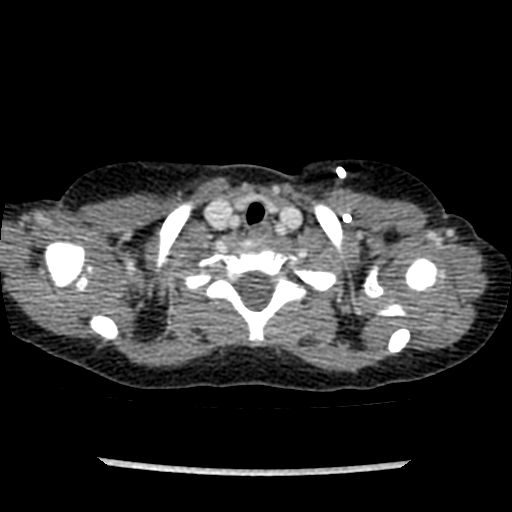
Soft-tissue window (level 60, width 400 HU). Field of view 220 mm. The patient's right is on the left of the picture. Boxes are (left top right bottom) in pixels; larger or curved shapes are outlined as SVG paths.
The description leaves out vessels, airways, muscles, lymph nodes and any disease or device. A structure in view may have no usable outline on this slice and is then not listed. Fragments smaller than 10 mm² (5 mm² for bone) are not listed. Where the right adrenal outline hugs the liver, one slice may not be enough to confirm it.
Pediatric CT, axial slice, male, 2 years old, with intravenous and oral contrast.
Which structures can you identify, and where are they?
Vertebral canal: outline M249 271H260L264 273L269 278L270 281V299L268 303L260 310L249 309L243 303L238 291L239 278Z
Esophagus: (247 222 272 239)
Bone: outline M56 242L69 243L80 246L84 252V260L79 273L74 279L63 286H59L56 284L52 278L46 261L47 247Z; (91 316 117 338); outline M183 205L190 206L188 216L171 244L168 253L165 256V260L160 265H158L160 231L162 226L167 217L174 210Z; (186 274 210 289); outline M264 250H270L275 255H292L295 257V260L291 263L290 259H286L281 264L278 272L272 275L261 270L254 269L243 271L238 275L235 274L232 279L228 275L226 262L221 258L215 261L213 264H199L202 260L210 258L216 254H221L224 256L232 255L239 258L243 253L258 254Z; outline M280 278L296 284L305 292L299 299L287 301L274 312L262 328L263 338L261 340H252L249 338L250 330L248 323L229 300L225 297H210L206 294L209 286L221 279L229 283L246 308L251 311L260 312L269 304Z; outline M295 270L329 272L335 276V281L327 289L319 290L304 281L295 272Z; (298 250 306 257); outline M319 205L325 206L331 210L339 222L342 232L339 248L333 243L325 232L316 216L315 208Z; (364 268 383 297); (379 304 404 315); (388 328 409 352); outline M421 258L429 261L435 266L436 274L435 280L431 285L422 290H417L410 287L406 282V273L412 264L416 260Z
Body surface (skin): outline M338 158L376 160L412 174L448 209L510 257V303L490 337L465 360L429 377L368 390L309 392L264 386L140 389L108 380L26 342L13 329L1 304L4 300L0 272L1 213L19 202L55 196L96 168L117 162L161 160L250 164L292 170Z